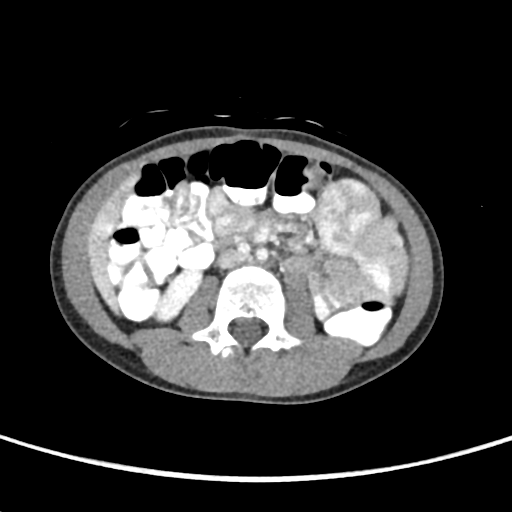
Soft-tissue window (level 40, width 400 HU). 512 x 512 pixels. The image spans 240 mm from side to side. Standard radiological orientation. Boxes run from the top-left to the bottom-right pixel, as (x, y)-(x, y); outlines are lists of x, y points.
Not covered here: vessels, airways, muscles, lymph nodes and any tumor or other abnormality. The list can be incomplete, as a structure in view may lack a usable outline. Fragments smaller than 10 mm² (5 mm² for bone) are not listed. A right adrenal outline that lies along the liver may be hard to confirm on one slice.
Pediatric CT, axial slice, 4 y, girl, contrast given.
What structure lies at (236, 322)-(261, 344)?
Spinal canal.
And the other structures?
Liver: outline (136, 171) (138, 173) (124, 198) (118, 219) (108, 234) (106, 244) (106, 272) (117, 303) (118, 314) (116, 315) (98, 291) (92, 279) (88, 260) (88, 241) (93, 220) (101, 206) (120, 183)
Large intestine: outline (118, 224) (135, 226) (145, 250) (163, 245) (170, 248) (177, 258) (175, 274) (164, 287) (155, 313) (140, 322) (134, 322) (123, 314) (108, 273) (110, 235); outline (243, 138) (260, 139) (287, 153) (320, 158) (330, 163) (333, 176) (322, 188) (310, 211) (297, 214) (277, 212) (269, 199) (258, 207) (236, 205) (226, 197) (221, 183) (212, 182) (206, 173) (194, 174) (187, 169) (186, 160) (191, 153); (323, 298)-(392, 346)
Small intestine: outline (169, 155) (182, 155) (188, 173) (205, 175) (210, 183) (220, 185) (231, 205) (252, 209) (270, 207) (277, 214) (294, 215) (307, 225) (306, 232) (303, 235) (277, 233) (258, 245) (248, 240) (232, 242) (214, 257) (205, 270) (181, 267) (178, 254) (165, 243) (146, 248) (140, 229) (133, 223) (123, 222) (121, 215) (142, 165); outline (342, 177) (355, 179) (374, 192) (379, 198) (381, 214) (384, 216) (390, 212) (394, 216) (407, 247) (408, 267) (403, 293) (394, 304) (379, 297) (365, 297) (336, 309) (320, 321) (304, 276) (287, 273) (285, 261) (307, 254) (317, 246) (311, 214) (326, 185)
Right kidney: outline (190, 269) (197, 270) (201, 273) (201, 279) (196, 289) (184, 305) (172, 317) (165, 320) (158, 319) (156, 316) (157, 310) (167, 288) (177, 275)
Skeleton: outline (244, 266) (261, 268) (278, 281) (284, 301) (283, 328) (299, 343) (275, 351) (268, 347) (253, 349) (269, 331) (269, 325) (256, 315) (241, 315) (227, 324) (227, 331) (236, 343) (228, 347) (231, 351) (226, 356) (223, 356) (220, 350) (214, 354) (207, 341) (192, 337) (195, 332) (208, 327) (214, 320) (220, 289) (228, 274)
Outer skin contour: outline (212, 125) (242, 130) (292, 128) (321, 136) (376, 163) (413, 195) (429, 218) (439, 242) (443, 289) (429, 332) (404, 361) (355, 389) (321, 401) (305, 404) (225, 401) (183, 396) (147, 385) (110, 365) (74, 334) (60, 312) (50, 276) (52, 240) (70, 199) (95, 171) (117, 156) (177, 130)